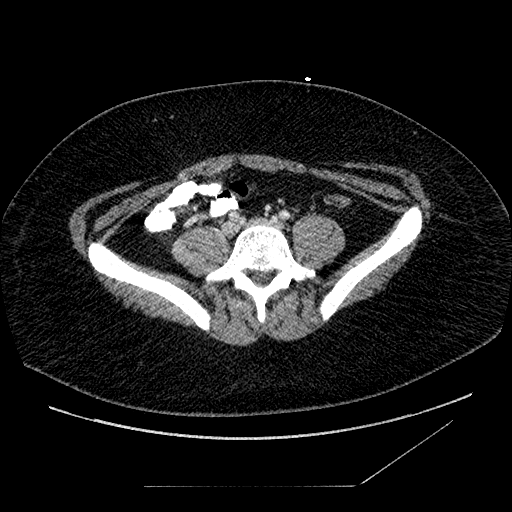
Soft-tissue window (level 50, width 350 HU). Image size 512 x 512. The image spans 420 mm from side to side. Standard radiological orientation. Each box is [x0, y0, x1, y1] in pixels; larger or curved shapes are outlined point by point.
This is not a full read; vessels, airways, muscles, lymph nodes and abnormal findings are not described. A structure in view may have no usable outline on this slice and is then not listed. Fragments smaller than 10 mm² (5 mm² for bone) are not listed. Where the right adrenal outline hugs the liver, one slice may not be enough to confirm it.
Axial CT image, male, 16 years old, IV and oral contrast given.
Structures:
Small intestine: outline 190,182 220,183 236,200 238,206 235,209 215,217 210,201 200,194 190,202 175,205 172,208 175,221 167,229 163,231 149,231 146,229 144,226 145,219 166,195 175,187. The large intestine is at [228, 178, 253, 200]; [324, 194, 350, 208]. The bones are at outline 93,244 99,244 104,247 135,270 168,282 185,292 208,315 208,327 203,328 199,326 179,306 158,293 111,277 96,269 88,255 88,250; outline 253,226 265,226 278,230 283,235 293,259 313,272 312,275 306,275 300,279 291,279 286,287 270,294 265,302 265,316 262,320 258,318 253,297 247,291 237,287 231,277 208,278 229,259 240,234 with a hole 246,268 272,269 276,275 267,285 257,286 244,273; outline 412,208 416,208 421,215 421,226 416,236 357,282 335,310 325,318 322,314 321,307 326,296 351,269 374,254 388,240 404,215. Skin surface: outline 244,80 313,82 365,96 434,132 479,169 498,194 510,220 510,289 497,334 464,359 380,397 320,411 241,419 189,419 131,411 77,393 31,370 24,362 12,332 1,290 0,271 1,221 26,178 64,137 113,106 169,90.